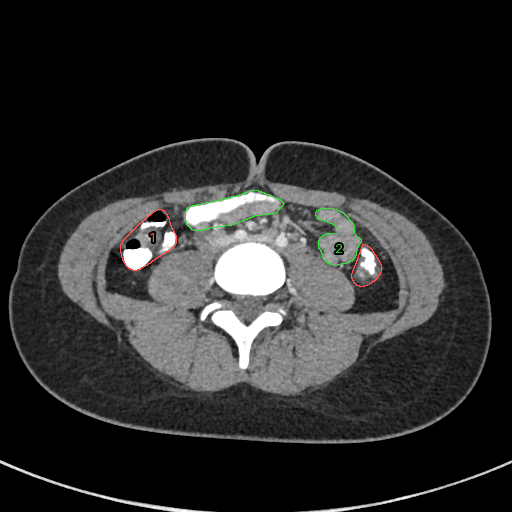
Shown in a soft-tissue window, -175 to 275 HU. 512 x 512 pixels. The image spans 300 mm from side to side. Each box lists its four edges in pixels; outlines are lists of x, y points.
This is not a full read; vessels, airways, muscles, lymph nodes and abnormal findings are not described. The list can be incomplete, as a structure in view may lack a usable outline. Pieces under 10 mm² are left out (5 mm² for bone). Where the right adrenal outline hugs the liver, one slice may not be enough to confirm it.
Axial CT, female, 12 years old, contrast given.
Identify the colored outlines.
1: large intestine
2: small intestine
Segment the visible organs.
| Structure | Location |
|---|---|
| Large intestine | left=120, top=209, right=176, bottom=270; left=351, top=244, right=382, bottom=286 |
| Small intestine | outline (249, 190) (264, 192) (280, 199) (284, 203) (276, 213) (255, 215) (231, 225) (193, 230) (186, 224) (185, 211) (187, 207) (235, 196); left=315, top=208, right=361, bottom=265 |
| Bones | left=201, top=302, right=221, bottom=319; outline (220, 310) (231, 310) (239, 321) (246, 327) (248, 327) (265, 311) (276, 312) (282, 317) (280, 323) (262, 328) (254, 337) (249, 349) (248, 364) (245, 368) (241, 368) (239, 366) (240, 354) (238, 345) (234, 338) (222, 327) (217, 325) (212, 319) (214, 313); outline (247, 242) (264, 244) (281, 259) (285, 278) (283, 283) (270, 293) (264, 295) (233, 293) (224, 289) (214, 278) (216, 265) (221, 256) (234, 246) |
| Skin surface | outline (199, 138) (231, 139) (255, 151) (280, 142) (301, 141) (347, 152) (392, 176) (435, 208) (461, 233) (483, 273) (491, 308) (491, 335) (477, 381) (452, 411) (417, 431) (358, 443) (287, 443) (195, 437) (131, 429) (90, 417) (58, 400) (33, 377) (18, 353) (8, 315) (10, 285) (30, 229) (57, 200) (90, 178) (149, 150) |